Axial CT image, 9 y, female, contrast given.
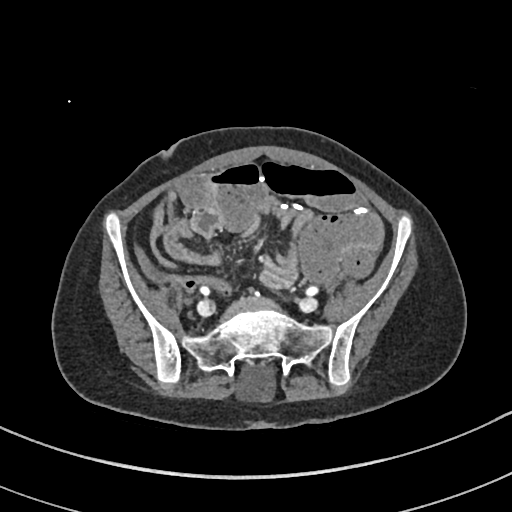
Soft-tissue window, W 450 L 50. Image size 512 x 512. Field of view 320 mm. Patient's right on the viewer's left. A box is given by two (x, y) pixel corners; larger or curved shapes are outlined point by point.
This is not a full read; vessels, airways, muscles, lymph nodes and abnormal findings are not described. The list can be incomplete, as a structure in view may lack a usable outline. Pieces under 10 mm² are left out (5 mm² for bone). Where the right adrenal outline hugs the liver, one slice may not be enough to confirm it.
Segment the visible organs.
[{"structure": "large bowel", "location": ["outline (263, 161) (335, 170) (358, 188) (383, 227) (379, 253) (366, 278) (344, 277) (339, 282) (327, 283) (308, 281) (302, 272) (297, 240) (314, 218) (323, 212) (308, 205) (302, 197) (273, 191) (255, 211) (253, 223) (239, 231) (226, 228) (220, 220) (220, 212) (214, 207) (190, 207) (179, 195) (166, 202) (163, 229) (154, 239) (154, 244) (158, 252) (177, 267) (167, 268) (159, 263) (149, 241) (153, 209) (169, 188) (176, 191) (174, 182) (177, 179) (219, 172) (239, 163)", "outline (168, 274) (216, 276) (227, 283) (231, 287) (232, 292) (230, 295) (226, 296) (221, 294) (212, 285) (200, 283) (192, 293) (181, 285) (169, 280) (167, 278)"]},
{"structure": "small bowel", "location": ["outline (170, 202) (174, 203) (174, 213) (182, 219) (186, 219) (199, 208) (207, 208) (216, 212) (218, 225) (209, 239) (195, 235) (180, 241) (186, 248) (202, 255) (220, 250) (222, 261) (219, 265) (187, 263) (175, 259) (167, 252) (162, 237) (167, 225) (168, 204)", "outline (271, 194) (281, 203) (299, 204) (312, 212) (312, 218) (300, 230) (295, 239) (297, 278) (292, 286) (281, 290) (266, 287) (261, 282) (260, 275) (263, 269) (264, 254) (269, 258) (273, 258) (279, 256) (288, 248) (291, 241) (290, 229) (283, 229) (280, 219) (276, 215) (264, 212) (261, 214) (257, 230) (247, 237) (242, 237) (243, 233) (253, 227) (259, 209)"]},
{"structure": "bone", "location": ["outline (111, 214) (116, 216) (119, 223) (125, 266) (135, 293) (156, 321) (172, 334) (177, 344) (180, 367) (179, 376) (176, 381) (166, 382) (158, 378) (152, 330) (126, 283) (116, 249) (106, 227) (106, 219)", "outline (260, 310) (272, 310) (309, 328) (327, 327) (331, 331) (331, 339) (308, 365) (294, 363) (285, 375) (282, 361) (277, 355) (237, 358) (233, 362) (234, 369) (230, 376) (220, 368) (203, 369) (183, 344) (185, 338) (211, 337) (215, 329) (239, 313)", "outline (403, 217) (409, 220) (409, 235) (391, 277) (380, 294) (359, 318) (355, 326) (348, 355) (347, 366) (349, 378) (345, 383) (338, 385) (330, 380) (329, 375) (330, 355) (336, 330) (338, 326) (359, 312) (377, 293) (385, 281) (394, 257) (398, 225)"]},
{"structure": "body surface (skin)", "location": ["outline (236, 126) (287, 126) (326, 136) (384, 172) (429, 211) (457, 266) (467, 309) (461, 349) (450, 368) (434, 384) (416, 395) (363, 415) (330, 423) (238, 433) (179, 427) (109, 411) (89, 403) (68, 384) (54, 354) (51, 321) (62, 268) (83, 223) (110, 191) (153, 155) (188, 136)"]}]